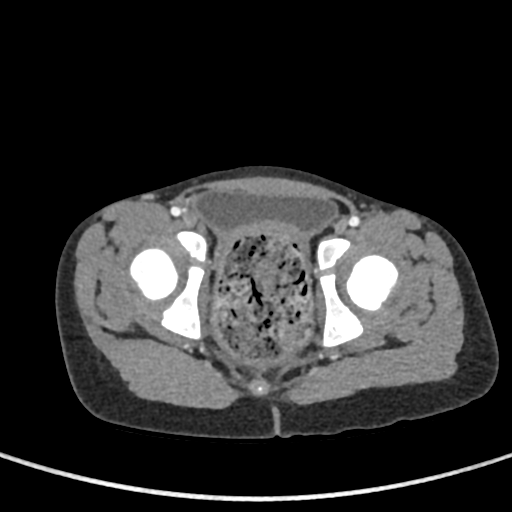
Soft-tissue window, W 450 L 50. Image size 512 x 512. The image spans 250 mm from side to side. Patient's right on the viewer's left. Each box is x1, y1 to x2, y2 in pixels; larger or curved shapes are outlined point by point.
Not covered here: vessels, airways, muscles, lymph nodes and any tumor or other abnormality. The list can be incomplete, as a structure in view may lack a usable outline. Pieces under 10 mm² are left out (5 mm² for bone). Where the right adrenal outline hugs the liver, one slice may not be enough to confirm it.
Axial CT image, 5-year-old girl, with contrast.
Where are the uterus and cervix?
Outline [259, 223, 274, 223, 285, 226, 296, 232, 299, 235, 299, 238, 296, 239, 281, 231, 269, 229, 255, 229, 240, 234, 236, 234, 236, 232, 242, 228].
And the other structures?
Right proximal femur: x1=129 y1=248 x2=176 y2=299
Urinary bladder: outline [211, 189, 320, 196, 334, 201, 338, 211, 329, 223, 311, 234, 301, 233, 287, 225, 271, 221, 257, 222, 221, 233, 210, 227, 193, 206, 193, 201, 199, 193]
Rectum: outline [254, 231, 283, 234, 300, 247, 307, 262, 313, 308, 311, 334, 304, 346, 286, 359, 266, 366, 246, 363, 225, 351, 212, 332, 210, 319, 213, 288, 222, 255, 235, 238]
Left proximal femur: x1=347 y1=255 x2=397 y2=309
Other bones: outline [192, 266, 197, 266, 203, 270, 203, 275, 197, 291, 196, 302, 200, 332, 198, 338, 191, 338, 174, 332, 163, 326, 161, 323, 164, 311, 171, 306, 186, 287, 188, 271]; x1=177 y1=231 x2=206 y2=261; x1=318 y1=238 x2=350 y2=269; outline [330, 274, 335, 276, 334, 286, 337, 296, 358, 319, 362, 327, 362, 332, 358, 336, 349, 340, 336, 345, 326, 346, 323, 344, 326, 320, 326, 303, 320, 278, 324, 275]
Skin surface: outline [248, 165, 276, 165, 311, 172, 417, 212, 446, 229, 461, 246, 473, 269, 495, 335, 497, 372, 487, 391, 461, 407, 423, 419, 377, 429, 274, 439, 168, 435, 123, 427, 92, 414, 72, 387, 58, 333, 56, 275, 67, 240, 82, 221, 108, 204, 207, 172]